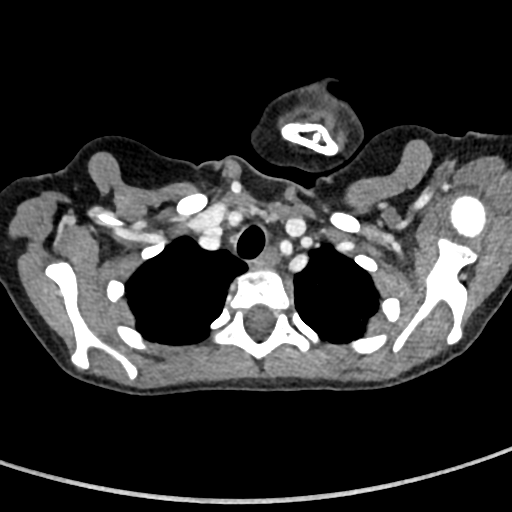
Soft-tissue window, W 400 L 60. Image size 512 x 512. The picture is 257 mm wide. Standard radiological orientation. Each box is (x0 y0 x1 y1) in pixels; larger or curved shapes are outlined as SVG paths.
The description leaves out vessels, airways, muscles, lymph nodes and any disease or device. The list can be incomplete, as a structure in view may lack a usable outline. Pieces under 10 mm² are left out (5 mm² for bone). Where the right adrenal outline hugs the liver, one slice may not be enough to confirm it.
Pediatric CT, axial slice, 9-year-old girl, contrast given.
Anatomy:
Vertebral canal: (244 303 274 340)
Right lung: outline M179 238L192 240L206 252L225 250L246 268L225 286L221 310L207 326L204 337L188 343H165L150 339L145 331L139 329L138 316L134 312L136 308L130 303L133 292L128 284L148 261Z; area 20.4 cm²
Left lung: outline M323 246H328L356 264L369 277L377 295L375 310L359 319L356 325L361 328L353 339L331 341L327 337L322 338L302 318L296 306V277L308 267L312 253Z; area 13.7 cm²
Esophagus: (263 246 281 264)
Bone: outline M61 262L68 264L75 275L77 288L76 305L87 328L103 344L122 355L135 367L137 372L135 377L130 378L122 363L100 347L90 345L86 349L88 360V366L86 368L72 361V356L76 350L73 326L67 314L64 298L59 286L45 273L49 265Z; (107 280 123 301); (117 326 144 349); (141 246 163 259); (177 193 207 216); (211 308 229 328); outline M238 311L242 313V322L245 332L257 344H261L271 335L278 316L283 314L287 318L288 324L308 342V348L305 351H302L296 345L284 342L258 358L237 345L218 343L215 340V336L233 321Z; (230 271 289 309); (282 123 338 155); (292 313 317 342); (331 213 359 232); (338 242 352 249); (353 334 386 353); (354 255 377 271); (382 298 399 321); outline M440 239H446L459 246H464L476 255V258L462 266L456 275L457 280L467 293L466 305L460 322L461 336L453 343H448L447 337L454 325V318L449 304L440 299L428 314L416 324L401 347L394 351L393 346L397 338L425 301L426 278L439 257L438 241Z; (451 196 485 237)
Body surface (skin): outline M308 86H320L336 94L371 131L413 125L449 134L510 133V297L475 341L448 363L420 377L390 387L358 391L213 390L132 395L91 385L63 370L1 290V187L19 178L55 170L86 144L105 136L128 138L167 156L190 161L246 156L251 151L252 133L265 108L280 95Z